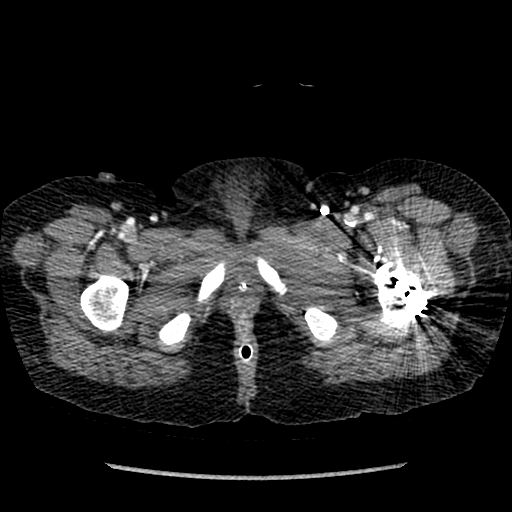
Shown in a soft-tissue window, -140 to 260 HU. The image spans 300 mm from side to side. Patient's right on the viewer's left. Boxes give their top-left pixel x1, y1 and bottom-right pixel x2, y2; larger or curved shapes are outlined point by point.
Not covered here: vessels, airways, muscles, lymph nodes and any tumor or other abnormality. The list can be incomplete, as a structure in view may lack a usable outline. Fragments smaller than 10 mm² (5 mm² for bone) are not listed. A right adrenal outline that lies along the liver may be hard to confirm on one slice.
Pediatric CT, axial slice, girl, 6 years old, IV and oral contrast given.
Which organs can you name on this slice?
Right proximal femur and left proximal femur.
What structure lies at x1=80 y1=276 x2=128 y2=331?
Right proximal femur.
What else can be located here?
Left proximal femur: x1=375 y1=262 x2=426 y2=324
Other bones: x1=160 y1=313 x2=190 y2=344; outline [219, 264, 223, 265, 223, 280, 207, 297, 201, 299, 200, 290, 204, 277]; outline [259, 259, 262, 259, 275, 270, 280, 282, 283, 284, 285, 288, 285, 290, 282, 293, 277, 291, 271, 284, 263, 278, 258, 268]; x1=305 y1=308 x2=337 y2=341
Skin surface: outline [253, 156, 287, 160, 313, 174, 357, 172, 396, 158, 429, 160, 464, 173, 496, 200, 510, 218, 510, 298, 489, 359, 468, 390, 446, 401, 399, 415, 367, 414, 307, 425, 285, 425, 249, 416, 199, 427, 178, 427, 92, 413, 37, 386, 20, 355, 1, 297, 1, 215, 5, 209, 18, 197, 43, 184, 59, 178, 90, 174, 104, 180, 137, 182, 160, 199, 168, 196, 176, 181, 196, 166, 215, 160]